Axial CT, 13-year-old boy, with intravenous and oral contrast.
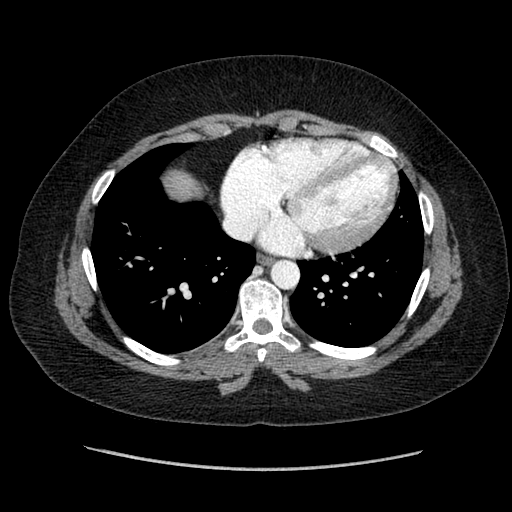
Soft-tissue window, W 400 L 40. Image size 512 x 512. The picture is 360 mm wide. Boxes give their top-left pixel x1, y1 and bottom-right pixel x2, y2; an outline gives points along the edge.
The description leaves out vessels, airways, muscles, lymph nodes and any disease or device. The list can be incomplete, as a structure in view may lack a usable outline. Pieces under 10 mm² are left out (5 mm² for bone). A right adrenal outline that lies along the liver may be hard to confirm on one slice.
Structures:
[{"structure": "spinal canal", "location": ["x1=254 y1=319 x2=270 y2=333"]},
{"structure": "right lung", "location": ["outline [169, 144, 187, 146, 172, 157, 157, 175, 163, 196, 175, 204, 204, 204, 225, 235, 250, 246, 255, 254, 249, 274, 237, 288, 235, 305, 227, 322, 206, 341, 171, 353, 157, 351, 141, 343, 114, 318, 100, 288, 92, 256, 96, 211, 112, 181, 143, 155] with a hole [120, 221, 128, 223, 132, 232, 131, 236, 126, 233, 127, 228, 120, 224] with a hole [135, 255, 142, 255, 149, 261, 134, 260, 133, 270, 127, 266, 123, 268, 123, 264] with a hole [213, 275, 219, 278, 214, 284, 211, 282] with a hole [181, 281, 190, 284, 190, 300, 184, 300, 179, 294, 172, 296, 166, 301, 164, 312, 160, 300, 148, 303, 162, 296, 167, 287, 176, 287]"], "area": "100.3 cm²"},
{"structure": "left lung", "location": ["outline [402, 174, 417, 199, 423, 231, 421, 268, 403, 312, 386, 333, 366, 345, 346, 347, 311, 335, 294, 318, 290, 308, 290, 299, 302, 276, 299, 263, 325, 259, 337, 262, 343, 254, 353, 259, 356, 256, 353, 252, 376, 234, 396, 207, 402, 188] with a hole [359, 265, 366, 269, 353, 280, 347, 274] with a hole [369, 271, 376, 275, 369, 278, 366, 275] with a hole [323, 273, 330, 276, 325, 284, 320, 278] with a hole [314, 285, 326, 294, 323, 307, 311, 288]"], "area": "56.6 cm²"},
{"structure": "heart", "location": ["outline [308, 135, 344, 138, 383, 154, 397, 170, 397, 194, 388, 215, 376, 231, 349, 250, 313, 258, 275, 254, 246, 241, 228, 224, 219, 202, 220, 184, 229, 164, 244, 147, 272, 138]"], "area": "87.6 cm²"},
{"structure": "esophagus", "location": ["x1=257 y1=253 x2=275 y2=265"]},
{"structure": "liver", "location": ["x1=162 y1=169 x2=203 y2=200"], "area": "4.9 cm²"},
{"structure": "bones", "location": ["outline [85, 249, 89, 251, 93, 263, 95, 273, 95, 288, 91, 285, 83, 266, 82, 253]", "outline [109, 171, 113, 172, 113, 176, 110, 182, 97, 201, 93, 202, 92, 194, 96, 184, 100, 178]", "outline [125, 338, 133, 340, 153, 352, 170, 357, 178, 361, 170, 365, 161, 365, 154, 363, 132, 350, 124, 341]", "outline [257, 280, 267, 282, 278, 290, 281, 296, 282, 327, 299, 343, 294, 350, 289, 350, 275, 341, 262, 344, 247, 341, 232, 351, 226, 348, 227, 340, 238, 334, 244, 326, 240, 304, 241, 289, 244, 284] with a hole [259, 317, 267, 318, 272, 324, 273, 329, 269, 333, 261, 335, 252, 329, 253, 322]", "x1=257 y1=348 x2=266 y2=360", "outline [317, 342, 341, 348, 371, 347, 374, 348, 374, 351, 363, 358, 354, 360, 343, 359, 325, 354, 311, 345]", "outline [373, 136, 377, 136, 387, 143, 397, 153, 397, 156, 393, 157, 390, 155, 386, 155, 371, 146, 370, 142]", "outline [426, 269, 429, 271, 427, 285, 415, 309, 409, 315, 408, 313, 412, 295, 420, 276]", "x1=419 y1=194 x2=433 y2=232"]},
{"structure": "skin surface", "location": ["outline [252, 54, 322, 58, 377, 76, 415, 104, 482, 177, 501, 220, 510, 260, 510, 295, 491, 352, 479, 371, 460, 387, 400, 415, 359, 423, 296, 429, 269, 425, 239, 428, 179, 425, 129, 417, 66, 393, 44, 372, 21, 342, 9, 307, 20, 229, 34, 193, 65, 149, 110, 100, 132, 84, 175, 66]"]}]